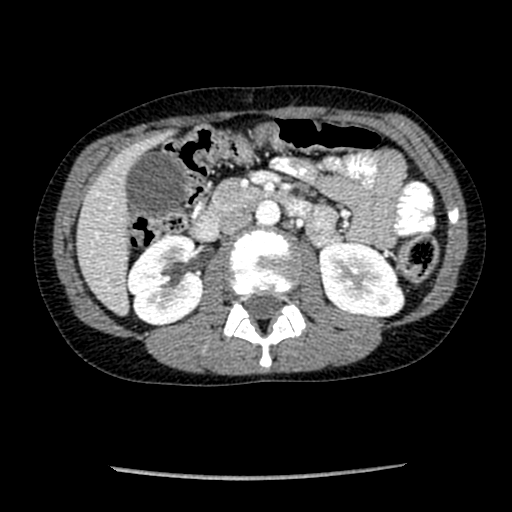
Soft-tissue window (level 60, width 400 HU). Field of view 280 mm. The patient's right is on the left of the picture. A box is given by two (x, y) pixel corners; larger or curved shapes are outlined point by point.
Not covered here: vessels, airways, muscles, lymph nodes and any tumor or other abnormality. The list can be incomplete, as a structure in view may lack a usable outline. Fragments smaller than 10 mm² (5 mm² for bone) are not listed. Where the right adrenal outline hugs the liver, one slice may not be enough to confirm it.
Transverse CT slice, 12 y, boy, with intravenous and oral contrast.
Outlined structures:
- Liver: outline (169, 131) (173, 132) (168, 137) (134, 158) (123, 177) (128, 214) (128, 310) (126, 314) (119, 315) (92, 292) (82, 274) (76, 248) (82, 205) (96, 179) (122, 150)
- Gallbladder: outline (156, 152) (169, 154) (180, 162) (186, 176) (186, 193) (177, 206) (163, 213) (151, 215) (141, 213) (130, 205) (125, 193) (125, 183) (131, 166) (142, 156)
- Right kidney: outline (172, 235) (189, 238) (195, 251) (189, 261) (180, 261) (172, 267) (171, 279) (176, 282) (186, 275) (197, 276) (202, 283) (201, 296) (196, 306) (183, 317) (163, 324) (149, 323) (134, 312) (134, 296) (127, 286) (128, 275) (136, 261) (151, 245)
- Large bowel: outline (273, 117) (357, 124) (378, 133) (380, 143) (374, 149) (365, 150) (256, 150) (247, 164) (217, 157) (211, 164) (206, 192) (191, 207) (185, 228) (159, 237) (142, 250) (130, 246) (132, 214) (160, 216) (180, 206) (188, 195) (189, 177) (184, 162) (177, 155) (163, 151) (162, 145) (184, 136) (200, 124) (245, 136); (397, 234)-(439, 284)
- Duodenum: (190, 209)-(222, 242); (278, 197)-(311, 217)
- Pancreas: (208, 179)-(264, 209)
- Small bowel: outline (380, 149) (399, 150) (407, 164) (407, 179) (419, 181) (430, 189) (435, 227) (430, 231) (405, 235) (390, 248) (357, 241) (338, 241) (315, 247) (304, 228) (315, 205) (326, 204) (335, 209) (337, 217) (333, 228) (341, 236) (352, 222) (352, 211) (307, 181) (271, 169) (269, 162) (283, 156) (314, 163) (326, 155) (342, 157)
- Left kidney: outline (339, 243) (368, 246) (390, 265) (403, 294) (403, 304) (398, 311) (381, 317) (359, 315) (345, 311) (331, 302) (322, 283) (319, 258) (323, 248)
- Bone: outline (236, 303) (246, 311) (250, 323) (261, 338) (266, 338) (273, 331) (273, 325) (282, 314) (282, 309) (285, 306) (292, 304) (301, 314) (305, 326) (299, 335) (284, 338) (277, 343) (271, 343) (268, 346) (268, 354) (271, 363) (267, 367) (262, 366) (260, 364) (262, 346) (259, 343) (253, 343) (233, 334) (228, 336) (224, 333) (228, 316); outline (262, 229) (282, 236) (288, 244) (287, 250) (289, 253) (271, 258) (260, 255) (255, 264) (262, 269) (272, 270) (275, 274) (283, 277) (290, 282) (290, 287) (285, 291) (279, 292) (275, 291) (273, 283) (269, 283) (266, 289) (260, 289) (255, 286) (253, 292) (239, 294) (232, 286) (232, 282) (235, 280) (235, 272) (231, 268) (230, 258) (235, 248) (234, 244) (245, 234); (449, 208)-(458, 222)
- Body surface (skin): outline (282, 84) (342, 86) (399, 102) (427, 122) (461, 160) (481, 201) (485, 221) (485, 255) (473, 293) (452, 329) (432, 351) (409, 365) (384, 373) (333, 381) (168, 385) (121, 379) (87, 363) (68, 345) (52, 320) (40, 293) (34, 267) (34, 226) (38, 208) (64, 156) (88, 131) (108, 118) (168, 94) (216, 86)